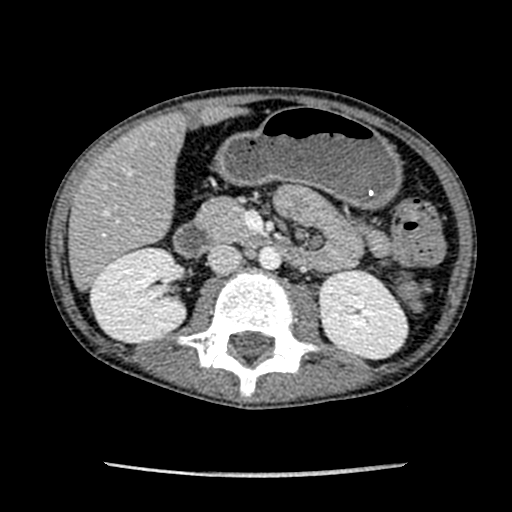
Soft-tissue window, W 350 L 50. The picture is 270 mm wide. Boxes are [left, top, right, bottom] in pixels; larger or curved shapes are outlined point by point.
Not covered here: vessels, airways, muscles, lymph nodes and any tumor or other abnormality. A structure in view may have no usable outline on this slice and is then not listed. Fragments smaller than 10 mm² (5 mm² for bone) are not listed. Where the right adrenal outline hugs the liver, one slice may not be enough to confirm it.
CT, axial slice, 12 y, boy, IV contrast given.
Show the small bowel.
Outline 283,184 309,188 349,215 363,218 387,236 391,254 386,258 379,258 366,248 358,264 352,267 331,273 308,267 310,252 320,251 324,247 324,233 316,226 293,223 277,211 273,201 274,194.
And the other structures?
- Liver: outline 173,112 182,113 184,134 174,164 173,208 166,231 159,239 112,258 98,270 90,286 81,292 72,279 68,253 68,221 78,188 96,160 113,142 137,126; [202, 107, 250, 125]
- Right kidney: outline 142,248 158,248 174,257 177,275 165,293 183,302 186,317 162,337 144,343 127,343 109,336 99,325 92,310 90,293 96,278 109,263
- Duodenum: [172, 221, 212, 258]; outline 255,236 262,236 295,246 303,253 303,262 300,265 292,264 272,244 263,244 259,247 257,254 253,258 246,257 243,253 243,245 249,239
- Gallbladder: [187, 111, 202, 129]
- Pancreas: [196, 194, 252, 242]
- Stomach: outline 289,106 331,110 380,134 393,148 401,165 403,181 396,195 385,206 367,210 323,189 294,180 272,179 255,186 238,186 225,181 215,166 215,155 220,146 230,136 254,130 271,113
- Left kidney: outline 345,270 357,270 375,277 402,308 407,321 407,336 393,355 383,359 355,355 334,344 324,331 319,307 320,289 330,276
- Large bowel: outline 412,197 428,200 436,209 446,250 441,260 435,265 407,269 402,265 394,251 391,224 396,206 401,201; [392, 270, 432, 315]
- Bone: outline 239,274 261,274 272,279 285,294 291,313 288,325 291,335 298,342 314,347 300,356 295,371 270,371 258,375 248,395 241,390 241,379 236,373 222,367 202,365 198,349 182,343 180,339 202,333 210,327 223,288 with a hole 247,329 275,338 274,356 254,370 242,367 225,352 228,336
- Body surface (skin): outline 234,86 319,89 371,104 425,137 446,158 461,180 473,211 477,238 470,294 457,326 444,345 402,382 352,399 281,409 237,409 189,397 119,371 90,354 64,323 48,283 45,232 54,195 70,166 100,135 149,106 192,92